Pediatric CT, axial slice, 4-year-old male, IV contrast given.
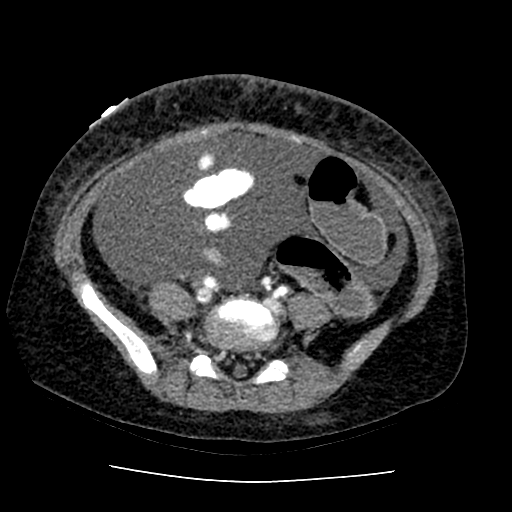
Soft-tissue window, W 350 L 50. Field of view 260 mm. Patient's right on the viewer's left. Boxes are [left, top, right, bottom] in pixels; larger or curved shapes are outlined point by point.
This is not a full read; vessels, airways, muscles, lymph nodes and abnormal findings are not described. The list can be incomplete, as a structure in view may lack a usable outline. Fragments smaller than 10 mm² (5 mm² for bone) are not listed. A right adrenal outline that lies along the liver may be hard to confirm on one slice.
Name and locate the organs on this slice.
| Label | Position |
|---|---|
| Small bowel | [182, 166, 255, 208]; [196, 151, 216, 172]; [204, 210, 233, 233] |
| Large bowel | [203, 247, 223, 264]; outline 327,154 337,154 355,168 359,184 352,198 377,214 385,225 387,243 384,258 373,266 351,264 378,303 377,309 363,320 336,314 317,295 274,263 276,246 286,235 300,233 322,237 310,215 306,185 311,166 |
| Bone | outline 86,284 91,287 104,307 145,344 155,364 154,370 149,373 141,370 134,362 125,344 116,333 97,314 85,305 82,298 82,291 83,286; [190, 355, 216, 377]; [218, 300, 272, 330]; [257, 360, 287, 382] |
| Body surface (skin) | outline 223,73 281,80 352,102 375,114 404,136 441,181 455,210 462,238 467,340 463,361 455,378 437,397 381,421 334,435 283,443 248,443 187,439 119,423 50,393 32,377 11,328 8,297 34,208 54,168 90,125 102,122 132,96 176,80 |